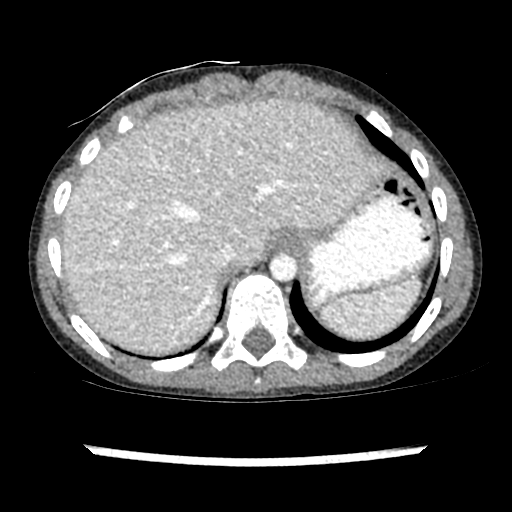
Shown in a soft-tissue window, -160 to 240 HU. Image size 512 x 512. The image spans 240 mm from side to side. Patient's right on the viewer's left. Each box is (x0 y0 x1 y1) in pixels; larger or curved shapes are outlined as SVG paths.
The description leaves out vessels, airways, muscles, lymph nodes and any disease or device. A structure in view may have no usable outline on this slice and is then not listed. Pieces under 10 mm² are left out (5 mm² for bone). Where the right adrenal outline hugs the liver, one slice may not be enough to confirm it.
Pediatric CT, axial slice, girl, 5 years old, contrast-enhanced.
On this slice:
[{"structure": "vertebral canal", "location": ["(243 325 273 355)"]},
{"structure": "left lung", "location": ["outline M296 287L299 290V297L305 310L322 330L330 334L340 342V346L338 348L332 349L315 341L300 324L292 310V304L290 302L292 292Z", "outline M362 121H365L370 126H372L406 156L415 173L414 175L396 157H393L382 150L367 135L361 125Z", "outline M418 311L420 313L416 321L400 337L384 344L377 345L378 341L383 340L400 329Z"]},
{"structure": "esophagus", "location": ["(269 229 304 254)"]},
{"structure": "liver", "location": ["outline M268 96L299 98L333 110L393 172L383 174L329 226L319 230L276 229L267 236L259 258L226 268L217 289L213 326L192 345L170 355L154 356L130 351L106 339L78 310L63 264V219L80 176L113 140L155 114L181 107Z"]},
{"structure": "spleen", "location": ["outline M413 278L421 280V291L417 300L398 324L381 335L368 339L349 338L329 328L319 317L321 308L334 298Z"]},
{"structure": "stomach", "location": ["outline M385 175L401 176L423 200L433 238L429 262L411 277L336 295L318 309H313L304 288L302 251L307 235L323 232L340 222Z"]},
{"structure": "bone", "location": ["(47 238 61 276)", "(53 181 71 213)", "outline M73 315L78 316L97 336L109 354L108 357L96 351L77 332L71 322V317Z", "(80 138 100 164)", "(118 116 132 132)", "outline M188 354H195L193 360L187 365L177 370L160 371L154 369L151 365L152 363L160 360L180 357Z", "(210 327 222 340)", "outline M250 275L265 276L279 288L286 311L287 336L306 355L304 363L297 369L281 360L260 366L235 359L220 370L213 366L212 359L229 335L227 321L231 294L238 283Z with a hole M258 318L273 335L276 343L257 361L241 344V340Z", "(339 351 384 367)", "(367 111 391 136)", "(411 149 428 177)", "outline M435 298H438L441 303L439 311L426 330L416 340L412 341L411 338L418 322L428 306Z", "(431 187 446 221)", "(440 238 453 275)"]},
{"structure": "body surface (skin)", "location": ["outline M225 62L301 63L348 75L378 92L404 113L452 169L467 197L479 233L482 257L480 287L473 309L460 331L441 351L412 373L380 387L340 395H308L248 403L165 397L122 387L98 377L73 359L49 332L32 292L28 248L36 205L56 162L100 109L130 86L166 70Z"]}]